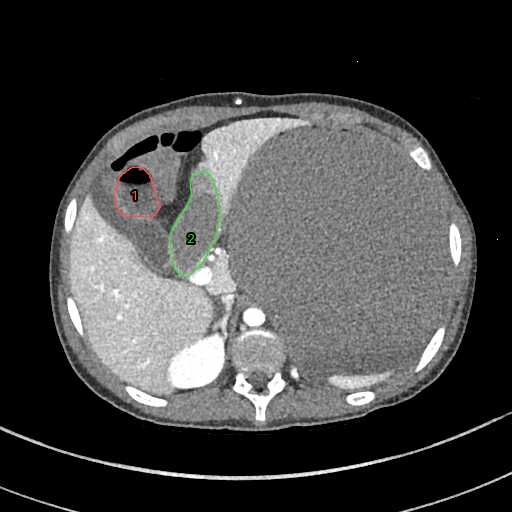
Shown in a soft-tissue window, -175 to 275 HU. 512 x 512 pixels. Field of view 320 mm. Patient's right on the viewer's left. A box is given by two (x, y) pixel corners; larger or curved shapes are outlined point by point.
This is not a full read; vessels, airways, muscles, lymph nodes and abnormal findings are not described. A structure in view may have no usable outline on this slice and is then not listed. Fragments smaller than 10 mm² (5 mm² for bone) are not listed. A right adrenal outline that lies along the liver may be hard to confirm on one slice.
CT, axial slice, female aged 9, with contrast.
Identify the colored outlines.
1: small intestine
2: duodenum
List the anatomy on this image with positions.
- Liver: outline (88, 195) (102, 219) (131, 244) (151, 273) (161, 279) (193, 284) (213, 305) (213, 317) (205, 333) (168, 360) (165, 379) (173, 390) (169, 395) (147, 391) (122, 379) (104, 362) (90, 340) (74, 297) (70, 263) (74, 229); outline (266, 117) (294, 118) (310, 123) (290, 127) (277, 133) (253, 152) (238, 180) (224, 215) (216, 180) (207, 169) (200, 167) (200, 163) (206, 159) (202, 150) (202, 139) (208, 133) (227, 124); outline (221, 250) (224, 250) (226, 253) (227, 268) (235, 284) (235, 289) (226, 293) (211, 294) (208, 291) (207, 286) (212, 280) (212, 272)
- Large intestine: outline (178, 128) (196, 128) (201, 132) (201, 138) (197, 145) (179, 161) (174, 196) (170, 202) (164, 202) (159, 198) (149, 170) (141, 165) (127, 167) (117, 176) (115, 185) (109, 188) (104, 186) (105, 167) (120, 151) (147, 135)
- Small intestine: (114, 166)-(160, 217)
- Gallbladder: (127, 218)-(173, 274)
- Right kidney: (168, 332)-(224, 388)
- Duodenum: outline (200, 171) (207, 172) (213, 180) (219, 201) (220, 216) (217, 233) (207, 255) (200, 266) (185, 277) (177, 272) (172, 263) (170, 232) (190, 199) (191, 177)
- Right adrenal gland: outline (230, 299) (232, 299) (230, 315) (225, 323) (227, 337) (224, 339) (221, 328) (219, 327) (216, 330) (213, 330) (212, 325) (225, 313) (226, 302)
- Stomach: outline (303, 127) (350, 129) (387, 142) (420, 168) (439, 198) (446, 220) (451, 262) (449, 296) (439, 325) (418, 356) (407, 363) (370, 373) (329, 373) (323, 379) (307, 379) (294, 364) (262, 308) (241, 296) (229, 248) (231, 216) (240, 182) (246, 167) (266, 143) (283, 132)
- Spinal canal: (249, 370)-(267, 387)
- Spleen: outline (388, 371) (390, 372) (390, 374) (386, 378) (371, 385) (358, 388) (339, 388) (331, 384) (328, 379) (328, 377) (331, 375) (365, 376)
- Bones: (65, 200)-(76, 231); outline (68, 298) (73, 300) (78, 310) (82, 326) (82, 333) (80, 333) (76, 329) (71, 320) (67, 307); outline (128, 386) (138, 389) (155, 398) (162, 399) (166, 403) (162, 406) (152, 406) (141, 403) (134, 399) (128, 393) (126, 390); outline (240, 373) (244, 376) (244, 379) (251, 386) (248, 391) (249, 394) (267, 396) (270, 392) (268, 383) (273, 379) (277, 373) (280, 375) (284, 382) (284, 385) (281, 390) (277, 392) (268, 401) (264, 412) (265, 418) (263, 420) (256, 419) (256, 407) (254, 403) (245, 395) (237, 392) (233, 388) (236, 383) (236, 377); (239, 330)-(273, 340); (347, 391)-(374, 405); outline (419, 147) (427, 156) (430, 166) (429, 168) (423, 168) (410, 155) (411, 152); outline (440, 328) (443, 328) (444, 332) (437, 351) (432, 358) (421, 369) (417, 371) (416, 368) (420, 362) (424, 350); (449, 224)-(461, 264)
- Skin surface: outline (212, 92) (311, 92) (355, 98) (397, 114) (431, 146) (471, 219) (477, 262) (471, 308) (457, 350) (438, 377) (418, 394) (402, 403) (348, 421) (257, 435) (146, 422) (105, 401) (77, 375) (58, 337) (50, 299) (50, 248) (62, 197) (92, 148) (121, 121) (152, 106)